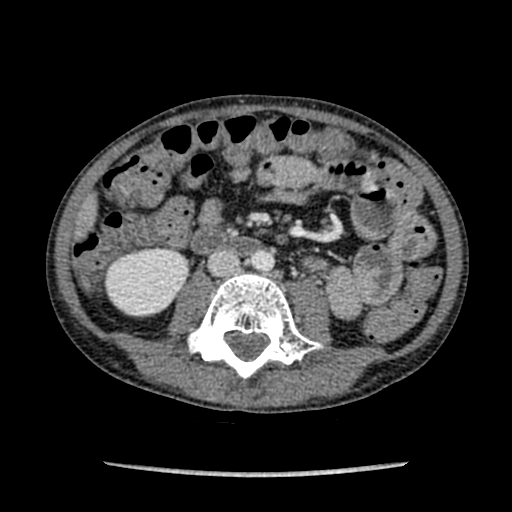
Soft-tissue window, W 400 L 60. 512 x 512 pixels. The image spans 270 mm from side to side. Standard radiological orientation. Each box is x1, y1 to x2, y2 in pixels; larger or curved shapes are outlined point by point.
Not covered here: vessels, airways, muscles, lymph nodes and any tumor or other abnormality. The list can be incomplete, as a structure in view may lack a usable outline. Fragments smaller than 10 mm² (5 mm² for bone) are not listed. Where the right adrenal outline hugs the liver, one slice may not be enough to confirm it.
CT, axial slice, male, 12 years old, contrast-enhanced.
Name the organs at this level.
Large intestine, liver, right kidney, small intestine and duodenum.
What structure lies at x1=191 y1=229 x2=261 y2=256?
Duodenum.
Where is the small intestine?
At x1=180 y1=152 x2=215 y2=190; x1=198 y1=197 x2=222 y2=228; x1=231 y1=165 x2=249 y2=183; outline [279, 155, 298, 156, 318, 164, 322, 160, 345, 159, 366, 165, 380, 184, 393, 190, 403, 212, 418, 208, 421, 211, 421, 216, 439, 236, 436, 250, 430, 255, 405, 260, 403, 283, 387, 299, 364, 305, 351, 319, 337, 317, 330, 307, 324, 276, 308, 271, 302, 262, 306, 258, 317, 257, 335, 267, 350, 267, 359, 249, 373, 241, 362, 239, 353, 228, 352, 197, 346, 191, 322, 188, 299, 204, 263, 200, 261, 194, 266, 188, 257, 181, 256, 168, 263, 160].
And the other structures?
Large intestine: outline [242, 113, 254, 114, 259, 119, 297, 117, 319, 128, 334, 126, 363, 148, 403, 164, 421, 183, 422, 195, 415, 206, 403, 210, 395, 189, 379, 180, 370, 164, 356, 157, 322, 158, 316, 150, 302, 153, 287, 146, 278, 152, 257, 149, 245, 164, 235, 167, 216, 148, 197, 151, 171, 175, 163, 196, 164, 200, 176, 195, 193, 200, 193, 234, 189, 245, 186, 248, 143, 245, 124, 251, 105, 268, 98, 291, 85, 293, 74, 273, 71, 246, 75, 239, 96, 228, 115, 207, 102, 188, 104, 172, 174, 124, 187, 122, 194, 125, 203, 120, 222, 120]; outline [410, 260, 421, 260, 427, 266, 440, 266, 443, 271, 439, 284, 430, 296, 424, 314, 411, 329, 391, 341, 370, 341, 363, 332, 364, 319, 372, 310, 386, 304, 402, 291, 406, 275, 405, 265]
Liver: outline [94, 189, 97, 191, 98, 195, 98, 206, 95, 221, 89, 229, 75, 235, 74, 225, 78, 213, 86, 198]
Right kidney: outline [152, 248, 166, 248, 180, 253, 188, 263, 187, 274, 165, 308, 153, 315, 134, 317, 121, 311, 109, 299, 105, 288, 106, 273, 118, 258]
Bones: outline [245, 274, 272, 282, 283, 295, 297, 331, 320, 347, 289, 364, 268, 359, 247, 377, 241, 376, 223, 359, 205, 360, 199, 351, 192, 351, 190, 335, 201, 326, 218, 289, 229, 279] with a hole [231, 329, 245, 333, 264, 332, 271, 342, 253, 361, 245, 362, 236, 357, 223, 340, 223, 334]
Skin surface: outline [235, 94, 313, 98, 355, 110, 408, 143, 447, 186, 457, 204, 467, 236, 469, 266, 465, 294, 457, 318, 443, 343, 426, 363, 407, 377, 373, 395, 325, 410, 278, 415, 217, 411, 151, 393, 113, 377, 92, 363, 62, 328, 48, 293, 46, 248, 58, 205, 74, 178, 103, 148, 141, 122, 187, 102]